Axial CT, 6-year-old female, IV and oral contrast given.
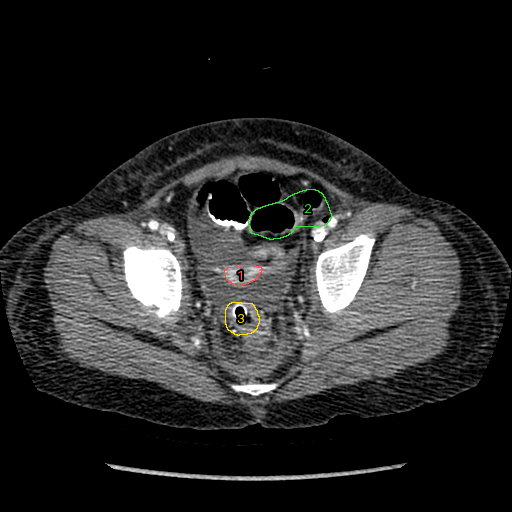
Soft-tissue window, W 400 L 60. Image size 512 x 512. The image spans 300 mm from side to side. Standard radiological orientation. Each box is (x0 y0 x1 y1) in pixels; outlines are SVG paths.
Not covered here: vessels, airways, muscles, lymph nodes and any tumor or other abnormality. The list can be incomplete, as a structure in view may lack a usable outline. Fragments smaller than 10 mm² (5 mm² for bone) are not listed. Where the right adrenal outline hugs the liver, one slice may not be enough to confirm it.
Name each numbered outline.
1: uterus and cervix
2: large intestine
3: rectum
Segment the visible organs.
Uterus and cervix: outline M241 265L260 266L262 270L254 280L245 284L235 285L226 279L224 275V270L227 267H236Z
Rectum: outline M231 302L252 303L254 305L259 316V323L257 328L253 332L237 335L227 329L225 324V309L227 305Z
Large intestine: outline M306 189L318 190L325 197L331 213V218L326 224L296 226L288 235L273 239L250 232L248 219L251 212Z
Skeleton: outline M132 246L143 250H166L179 265L181 275L179 306L163 317L158 315V308L155 305H145L137 299L128 286L124 267V253Z; (233 384 274 393); outline M360 235H365L373 241L363 279L355 295L346 306L338 311H328L323 305L318 291L316 267L324 254L339 249Z
Outer skin contour: outline M245 117L292 120L338 136L374 158L412 190L458 208L487 233L510 262V298L489 359L474 385L444 401L395 415H343L320 425L298 429L250 426L227 430L168 427L87 409L61 401L36 385L20 355L1 298V244L38 216L79 199L113 169L153 142L191 126Z